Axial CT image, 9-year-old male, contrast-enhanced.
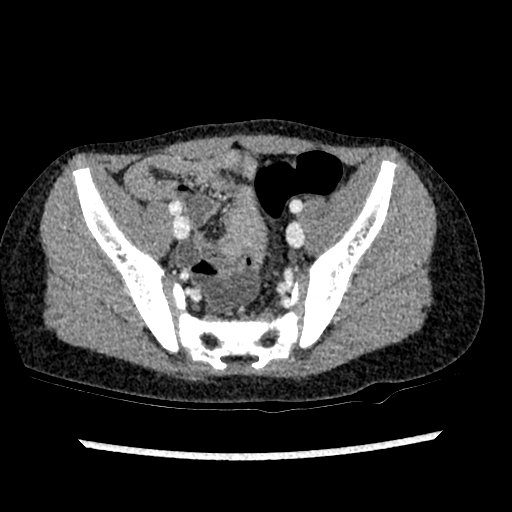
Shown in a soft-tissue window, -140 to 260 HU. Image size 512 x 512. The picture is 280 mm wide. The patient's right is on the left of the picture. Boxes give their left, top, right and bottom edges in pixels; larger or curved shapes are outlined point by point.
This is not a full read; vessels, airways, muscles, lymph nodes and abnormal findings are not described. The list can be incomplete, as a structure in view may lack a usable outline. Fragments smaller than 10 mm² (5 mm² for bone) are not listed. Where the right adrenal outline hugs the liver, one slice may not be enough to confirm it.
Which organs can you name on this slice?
Small bowel and large bowel.
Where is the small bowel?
Outline (230, 148) (246, 150) (259, 161) (251, 174) (250, 188) (265, 221) (268, 240) (258, 295) (251, 302) (230, 311) (208, 314) (203, 309) (200, 290) (190, 281) (189, 274) (173, 261) (175, 245) (194, 234) (182, 202) (179, 199) (138, 199) (125, 189) (122, 176) (131, 165) (152, 154) (202, 160).
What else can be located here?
Large bowel: outline (310, 149) (322, 149) (336, 155) (344, 165) (343, 178) (336, 190) (328, 196) (299, 194) (287, 202) (281, 226) (282, 255) (279, 270) (273, 280) (267, 281) (264, 274) (271, 230) (254, 194) (253, 176) (257, 168) (267, 161) (279, 158) (291, 160) (298, 153)
Bone: outline (80, 168) (89, 168) (101, 200) (124, 237) (163, 270) (160, 280) (172, 316) (178, 346) (176, 351) (165, 348) (153, 334) (140, 315) (121, 273) (89, 230) (73, 175); left=173, top=284, right=185, bottom=309; outline (290, 312) (298, 317) (297, 338) (291, 344) (286, 358) (272, 358) (262, 368) (252, 366) (259, 357) (249, 352) (230, 352) (222, 355) (219, 358) (226, 365) (223, 369) (216, 369) (207, 361) (194, 360) (190, 350) (182, 344) (178, 333) (179, 316) (182, 313) (207, 322) (271, 323) with a hole (273, 327) (279, 330) (278, 342) (273, 347) (263, 348) (254, 344) (268, 328) with a hole (204, 331) (217, 336) (223, 342) (222, 346) (212, 351) (207, 350) (199, 339) (199, 335); left=293, top=283, right=298, bottom=300; outline (384, 160) (396, 165) (384, 222) (354, 266) (332, 318) (314, 342) (302, 347) (299, 342) (304, 324) (304, 303) (310, 268) (344, 236) (357, 219)
Body surface (skin): outline (255, 119) (286, 120) (341, 134) (392, 140) (416, 152) (447, 183) (467, 214) (483, 272) (481, 321) (465, 352) (447, 367) (426, 377) (374, 385) (345, 397) (306, 403) (160, 401) (72, 383) (32, 369) (18, 349) (1, 298) (0, 239) (1, 228) (34, 180) (59, 156) (80, 146) (135, 140) (197, 125)